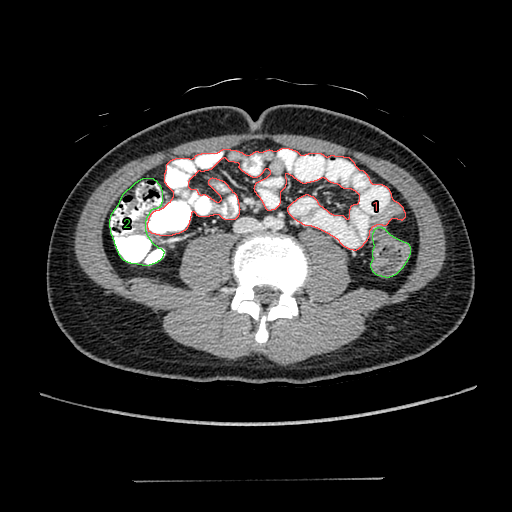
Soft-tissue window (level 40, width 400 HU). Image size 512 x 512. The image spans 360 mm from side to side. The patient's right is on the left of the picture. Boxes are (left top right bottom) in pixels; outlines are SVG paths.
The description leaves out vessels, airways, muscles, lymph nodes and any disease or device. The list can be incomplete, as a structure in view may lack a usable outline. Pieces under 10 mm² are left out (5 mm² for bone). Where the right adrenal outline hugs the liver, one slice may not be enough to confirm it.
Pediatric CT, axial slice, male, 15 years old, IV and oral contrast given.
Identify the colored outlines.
1: small intestine
2: large intestine
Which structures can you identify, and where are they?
- Large intestine: outline M142 178H153L162 190L161 205L150 211L145 221V230L151 241L164 253L160 260L149 265L123 260L118 254L109 227L110 215L122 194Z; outline M377 227L384 228L391 235L408 243L410 246V254L403 267L396 274L389 277L375 274L370 267V263L373 258L372 250L374 246L372 233Z
- Small intestine: outline M281 148L295 150L301 155L321 153L327 157H349L373 184H382L389 189L392 198L403 207L405 217L402 220L392 218L386 225L373 226L361 247L349 249L328 233L294 219L287 207L308 194L330 213L347 219L350 206L359 200L354 190L323 177L302 183L286 173L279 205L267 210L253 188L270 171L266 168L259 176L252 177L242 171L237 162L224 157L211 169L199 170L189 180L188 186L218 202L221 198L208 180L212 177L224 181L238 199L240 209L235 219H224L218 214L198 216L193 211L187 228L179 233L159 235L148 231L150 214L162 208L173 196L164 182L166 164L170 160L191 159L197 154L216 153L222 149L249 155L255 151Z
- Skeleton: outline M258 236L289 238L300 248L306 264L305 278L291 294L297 306V313L291 317H267L264 321L267 338L263 342L257 341L256 333L262 319L278 303L282 291L268 284L253 287V300L259 308L257 317L239 312L232 307V301L240 285L233 267L236 251L241 245Z
- Outer skin contour: outline M283 104L325 108L372 124L410 149L441 181L465 225L475 273L469 307L455 330L436 347L409 361L312 383L164 379L116 369L81 353L58 326L46 287L52 231L62 206L78 181L123 140L177 114L209 106H230L256 115Z